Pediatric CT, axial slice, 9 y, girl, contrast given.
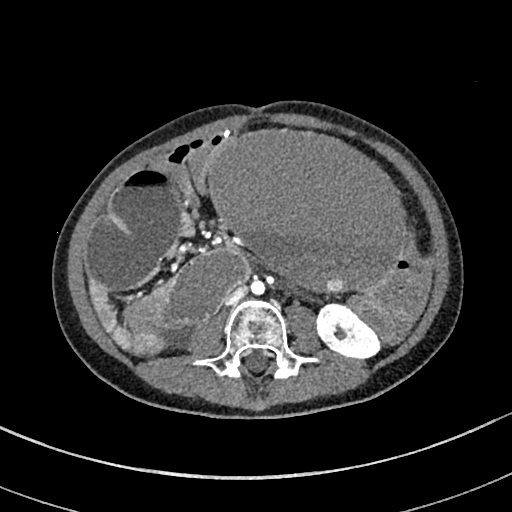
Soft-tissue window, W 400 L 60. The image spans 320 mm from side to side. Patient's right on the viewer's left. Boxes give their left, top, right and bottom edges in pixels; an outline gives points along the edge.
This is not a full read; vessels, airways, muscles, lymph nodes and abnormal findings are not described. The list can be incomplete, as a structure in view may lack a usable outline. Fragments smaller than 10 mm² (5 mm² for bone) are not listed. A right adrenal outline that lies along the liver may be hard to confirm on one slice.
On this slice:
[{"structure": "stomach", "location": ["outline (266, 130) (303, 131) (335, 139) (369, 158) (388, 177) (401, 203) (404, 239) (397, 260) (383, 280) (371, 287) (347, 292) (308, 287) (273, 267) (226, 223) (210, 193) (210, 161) (217, 150) (230, 140)"]},
{"structure": "small intestine", "location": ["outline (142, 169) (158, 172) (173, 183) (193, 223) (195, 236) (181, 237) (173, 257) (144, 285) (112, 290) (107, 294) (121, 328) (130, 329) (123, 315) (125, 308) (158, 288) (191, 259) (211, 250) (228, 250) (223, 232) (257, 260) (253, 262) (244, 256) (251, 271) (249, 278) (230, 293) (214, 315) (195, 327) (185, 347) (156, 356) (134, 355) (109, 336) (93, 310) (83, 265) (86, 237) (97, 214) (116, 189) (130, 175)", "left=286, top=281, right=296, bottom=288"]},
{"structure": "large intestine", "location": ["outline (235, 128) (237, 129) (236, 133) (221, 143) (207, 161) (205, 167) (206, 193) (194, 209) (189, 205) (173, 180) (162, 171) (151, 166) (158, 157) (184, 142)", "outline (410, 234) (432, 261) (432, 283) (425, 307) (410, 333) (401, 342) (388, 346) (377, 332) (352, 310) (347, 300) (380, 285) (389, 277)"]},
{"structure": "left kidney", "location": ["left=316, top=304, right=380, bottom=358"]},
{"structure": "bones", "location": ["outline (250, 300) (270, 304) (283, 320) (285, 340) (291, 352) (300, 357) (312, 359) (302, 362) (295, 374) (276, 377) (278, 368) (276, 353) (267, 347) (243, 349) (239, 354) (237, 376) (222, 375) (210, 365) (197, 363) (199, 360) (217, 358) (224, 353) (228, 341) (226, 327) (230, 317) (239, 305)"]},
{"structure": "skin surface", "location": ["outline (282, 100) (326, 104) (374, 124) (404, 144) (432, 176) (453, 216) (463, 260) (461, 306) (451, 333) (426, 363) (385, 393) (362, 403) (308, 415) (279, 419) (219, 419) (160, 409) (124, 395) (89, 369) (67, 341) (58, 321) (52, 293) (52, 264) (66, 219) (88, 186) (116, 155) (160, 126) (208, 106) (256, 106)"]}]